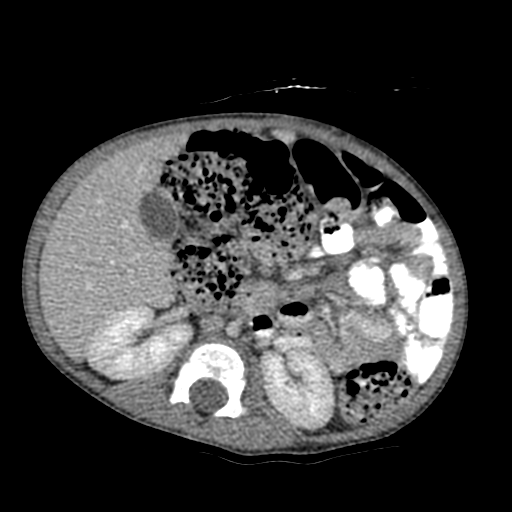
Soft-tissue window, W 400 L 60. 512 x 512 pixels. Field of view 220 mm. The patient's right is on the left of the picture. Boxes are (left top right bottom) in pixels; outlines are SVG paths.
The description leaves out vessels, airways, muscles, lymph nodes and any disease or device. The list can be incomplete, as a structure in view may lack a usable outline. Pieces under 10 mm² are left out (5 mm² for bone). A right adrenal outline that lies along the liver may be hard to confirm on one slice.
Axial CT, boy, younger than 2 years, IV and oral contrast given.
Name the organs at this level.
Liver, right kidney, gallbladder, large intestine, spinal canal, duodenum, pancreas, small intestine and left kidney.
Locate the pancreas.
At (240 279 279 291).
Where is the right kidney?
Outline M132 306H148L153 310L152 319L131 341L129 345L132 348L158 330L173 324L191 325L193 336L164 369L129 379L113 380L97 372L88 363L85 354L86 340L106 317Z.
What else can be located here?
- Liver: outline M174 133L187 134L181 148L162 161L157 183L146 187L136 201L137 216L145 235L153 242L168 246L169 263L162 271L170 289V304L159 307L137 303L110 311L84 337L83 360L75 363L50 333L42 312L40 264L50 228L70 194L102 162L136 143Z
- Gallbladder: outline M153 186L164 192L169 197L177 215V229L175 235L166 241H158L149 236L140 219V197L147 189Z
- Large intestine: outline M246 126L285 127L304 132L328 146L359 157L380 170L385 178L366 191L354 223L348 222L335 209L320 208L315 235L301 259L269 263L252 257L251 274L239 282L230 313L211 312L196 316L174 302L164 272L172 261L169 242L178 235L179 217L170 194L158 186L162 167L167 159L182 150L191 131Z; outline M386 359L400 362L407 368L416 383L413 393L388 416L361 427L351 426L343 417L338 403L343 376L351 368H356L363 362Z
- Spinal canal: outline M200 379L214 380L224 388L227 395V400L219 409L213 411H204L197 408L193 404L190 398L189 390L190 387Z
- Duodenum: outline M238 291L242 293L261 292L281 294V296L279 298L277 307L274 311L251 314L246 310L234 306Z
- Small intestine: outline M387 177L409 192L428 213L451 277L453 307L449 331L430 378L419 387L408 366L390 356L360 360L341 375L334 376L321 355L306 349L290 347L281 353L269 347L255 353L246 319L248 316L272 314L279 308L284 294L277 280L313 281L330 272L344 270L358 258L359 250L354 248L314 261L305 259L316 239L320 211L336 212L353 226L368 190L380 186Z
- Left kidney: outline M296 349L319 358L326 366L332 383L334 408L331 418L326 424L313 429L296 427L274 408L266 393L260 371L259 359L264 352L275 351L285 362L287 353Z
- Skeleton: outline M205 344H222L231 348L237 353L243 364L241 378L244 385L239 397L243 411L235 417L215 415L229 399L227 388L215 377H200L194 381L188 388L189 400L187 403L183 401L172 403L170 401L182 367L190 360L194 351Z
- Outer skin contour: outline M227 113L296 116L335 127L355 137L383 153L406 172L433 203L450 230L466 285V324L461 348L447 380L432 401L392 433L316 453L266 451L244 454L230 451L160 429L114 409L66 376L37 343L24 308L22 270L32 223L55 182L79 158L121 134L169 120Z